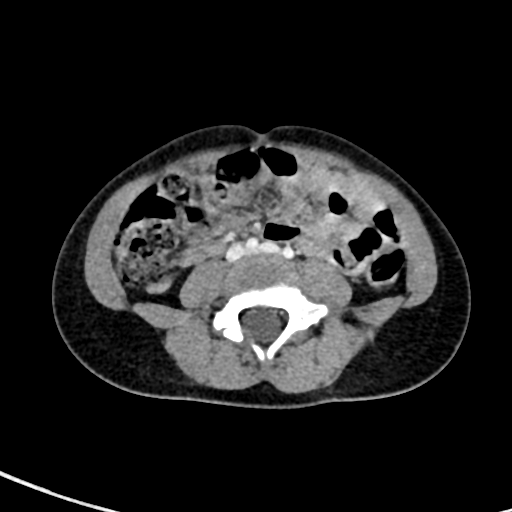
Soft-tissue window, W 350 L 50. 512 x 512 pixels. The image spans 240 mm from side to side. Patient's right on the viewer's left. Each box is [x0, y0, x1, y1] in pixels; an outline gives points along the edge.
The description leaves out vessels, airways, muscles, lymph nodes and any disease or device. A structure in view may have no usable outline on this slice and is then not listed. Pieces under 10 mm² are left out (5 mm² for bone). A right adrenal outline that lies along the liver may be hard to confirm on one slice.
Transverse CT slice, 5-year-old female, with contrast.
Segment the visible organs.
- Large intestine: outline 169,172 179,172 199,183 204,216 170,259 161,279 143,287 130,287 119,279 110,260 114,228 128,202 147,184; outline 395,246 403,247 406,252 405,262 400,275 395,281 387,285 379,287 370,285 366,281 365,277 368,264 377,255
- Small intestine: outline 257,144 309,150 353,168 388,202 402,229 403,241 377,252 366,263 362,273 350,277 325,261 304,254 290,243 276,243 254,236 244,238 229,230 223,237 227,245 220,256 189,266 171,267 173,258 206,216 201,182 177,167 206,154
- Skeleton: outline 268,288 295,290 309,302 323,305 327,309 326,313 315,323 293,332 270,358 267,356 267,351 288,324 289,314 284,308 258,303 241,309 237,314 242,335 240,341 234,341 226,337 223,334 225,328 216,329 213,323 216,314 234,296 256,290 263,291; [255, 348, 262, 357]
- Outer skin contour: outline 216,124 240,124 260,129 298,124 328,130 371,152 414,187 452,236 469,280 470,312 465,333 453,357 441,371 425,383 389,397 295,410 263,410 131,393 104,381 74,356 58,330 52,308 54,268 74,221 91,198 133,161 176,136